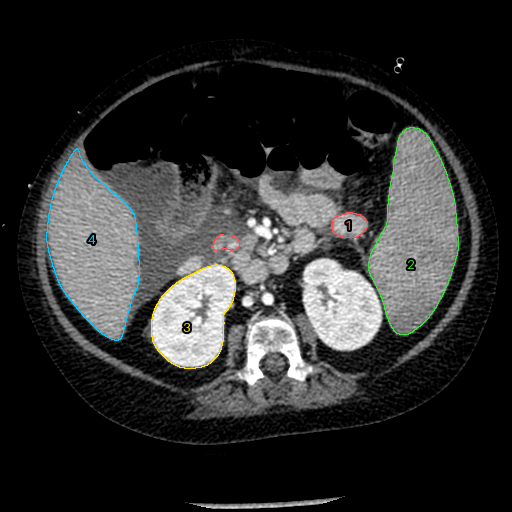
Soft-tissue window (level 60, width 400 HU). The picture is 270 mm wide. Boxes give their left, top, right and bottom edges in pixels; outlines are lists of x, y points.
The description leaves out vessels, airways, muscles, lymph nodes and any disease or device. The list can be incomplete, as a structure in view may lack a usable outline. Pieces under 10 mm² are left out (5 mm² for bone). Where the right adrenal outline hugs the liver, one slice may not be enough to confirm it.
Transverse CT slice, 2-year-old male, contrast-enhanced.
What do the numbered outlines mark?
1: pancreas
2: spleen
3: right kidney
4: liver
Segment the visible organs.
Liver: outline (76, 148) (89, 170) (132, 210) (135, 217) (138, 284) (118, 340) (99, 332) (68, 298) (58, 282) (48, 252) (46, 232) (51, 199) (60, 174). Large bowel: outline (172, 74) (183, 74) (193, 84) (193, 94) (183, 121) (208, 146) (215, 158) (217, 172) (202, 221) (187, 236) (167, 244) (159, 235) (155, 221) (174, 195) (177, 182) (175, 165) (164, 161) (155, 150) (146, 160) (133, 164) (119, 163) (109, 171) (100, 171) (90, 163) (83, 140) (93, 126) (120, 102); outline (246, 62) (311, 72) (316, 78) (301, 94) (299, 110) (292, 117) (281, 112) (270, 112) (257, 122) (249, 124) (241, 120) (226, 101) (198, 78) (200, 71) (211, 72); outline (358, 89) (378, 92) (407, 113) (407, 117) (393, 128) (390, 138) (377, 147) (368, 147) (348, 133) (346, 101) (347, 97). The right kidney is at outline (216, 264) (228, 268) (235, 280) (233, 300) (223, 315) (221, 349) (207, 365) (179, 367) (168, 361) (152, 341) (154, 308) (161, 296) (176, 282). Duodenum: left=176, top=255, right=201, bottom=275; left=230, top=251, right=251, bottom=270. Small bowel: outline (320, 80) (331, 82) (343, 92) (345, 134) (365, 149) (364, 165) (358, 174) (347, 178) (338, 189) (311, 186) (300, 182) (294, 175) (275, 179) (272, 185) (283, 192) (326, 195) (337, 204) (339, 213) (330, 218) (328, 225) (314, 230) (314, 248) (307, 253) (292, 254) (283, 273) (272, 273) (257, 283) (244, 283) (238, 272) (247, 269) (258, 258) (271, 257) (293, 237) (293, 231) (257, 194) (221, 164) (204, 137) (186, 120) (197, 82) (224, 102) (239, 122) (254, 127) (270, 114) (281, 114) (292, 120) (301, 111) (305, 91). Pancreas at outline (220, 234) (235, 236) (239, 241) (239, 246) (233, 250) (226, 248) (214, 250) (212, 247) (213, 242); outline (346, 212) (360, 214) (367, 221) (367, 227) (360, 235) (356, 237) (342, 237) (337, 235) (332, 230) (332, 219). Left kidney at outline (319, 258) (335, 260) (345, 269) (358, 272) (375, 292) (381, 306) (382, 319) (379, 328) (365, 345) (347, 350) (332, 348) (321, 339) (312, 325) (302, 300) (303, 272) (310, 262). Spleen: outline (409, 127) (426, 133) (446, 171) (455, 203) (458, 250) (448, 283) (432, 313) (412, 332) (399, 334) (388, 321) (382, 299) (369, 273) (368, 261) (387, 221) (398, 137). Bone: outline (269, 319) (280, 320) (289, 325) (293, 330) (300, 358) (311, 368) (311, 371) (302, 380) (290, 377) (287, 374) (290, 367) (289, 359) (281, 351) (265, 352) (258, 362) (258, 367) (263, 376) (252, 384) (240, 377) (238, 372) (248, 361) (250, 326). The body surface (skin) is at outline (223, 39) (262, 40) (295, 50) (337, 52) (372, 62) (395, 75) (428, 103) (450, 126) (476, 163) (487, 186) (497, 223) (499, 263) (493, 302) (477, 344) (462, 369) (443, 390) (414, 409) (391, 419) (345, 429) (228, 445) (182, 445) (137, 433) (98, 413) (71, 387) (40, 341) (20, 289) (17, 239) (28, 190) (46, 156) (79, 112) (130, 70) (169, 50).